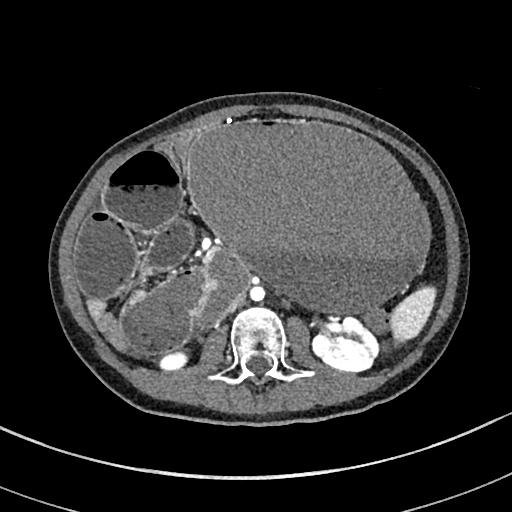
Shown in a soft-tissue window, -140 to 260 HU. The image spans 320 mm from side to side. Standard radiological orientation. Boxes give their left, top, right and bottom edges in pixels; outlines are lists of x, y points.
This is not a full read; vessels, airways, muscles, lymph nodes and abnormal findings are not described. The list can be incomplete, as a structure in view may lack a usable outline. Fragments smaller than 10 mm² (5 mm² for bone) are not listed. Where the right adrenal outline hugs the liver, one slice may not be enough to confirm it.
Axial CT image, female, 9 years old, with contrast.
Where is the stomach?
Outline (247, 122) (263, 127) (324, 123) (347, 128) (372, 139) (397, 161) (425, 208) (430, 237) (419, 269) (390, 299) (372, 309) (353, 314) (331, 313) (304, 305) (267, 282) (209, 226) (196, 208) (190, 191) (187, 163) (190, 145) (209, 129); 135.4 cm².
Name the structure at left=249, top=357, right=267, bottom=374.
Spinal canal.
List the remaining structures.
Small intestine: outline (143, 150) (157, 152) (172, 164) (181, 187) (180, 216) (194, 230) (193, 244) (177, 266) (153, 273) (147, 269) (143, 259) (154, 236) (131, 228) (129, 231) (137, 248) (138, 263) (128, 283) (105, 303) (104, 310) (117, 318) (130, 296) (151, 291) (192, 267) (201, 265) (204, 270) (193, 336) (175, 349) (136, 356) (114, 347) (94, 324) (74, 273) (72, 256) (78, 229) (96, 205) (105, 183) (124, 161); 69.7 cm²
Large intestine: outline (201, 126) (205, 127) (197, 133) (189, 141) (187, 145) (185, 156) (186, 176) (185, 179) (182, 179) (179, 176) (173, 161) (164, 153) (154, 148) (153, 144) (162, 137) (176, 132); outline (386, 306) (389, 306) (391, 308) (389, 327) (394, 343) (394, 348) (391, 351) (382, 352) (380, 350) (380, 343) (378, 338) (364, 322) (362, 316) (368, 312); 7.7 cm²
Right kidney: left=160, top=351, right=187, bottom=370; 1.6 cm²
Duodenum: outline (220, 249) (230, 251) (241, 261) (249, 274) (250, 284) (215, 324) (209, 328) (203, 328) (196, 323) (196, 319) (203, 295) (206, 266) (212, 256); left=260, top=121, right=275, bottom=125; 10.7 cm²
Left kidney: outline (347, 317) (354, 318) (363, 325) (373, 335) (377, 343) (377, 355) (374, 361) (370, 366) (361, 371) (347, 371) (336, 368) (319, 357) (312, 347) (313, 339) (319, 334) (327, 336) (334, 343) (347, 339) (363, 344) (363, 339) (357, 333) (349, 331) (344, 327) (342, 323); 8.3 cm²
Spleen: outline (431, 282) (434, 284) (434, 301) (426, 321) (414, 337) (404, 341) (401, 344) (397, 344) (392, 327) (392, 316) (395, 309) (407, 297); 6.3 cm²
Bones: outline (251, 308) (264, 308) (275, 314) (281, 323) (285, 338) (284, 362) (290, 368) (310, 372) (310, 375) (303, 375) (291, 380) (272, 377) (267, 372) (273, 365) (273, 359) (265, 353) (256, 352) (251, 354) (245, 362) (251, 374) (241, 381) (230, 383) (213, 377) (221, 375) (233, 367) (232, 329) (234, 321) (240, 313)
Skin surface: outline (274, 91) (314, 94) (359, 108) (403, 131) (434, 160) (455, 194) (469, 242) (469, 281) (459, 323) (442, 354) (415, 384) (396, 398) (354, 415) (317, 423) (242, 427) (207, 425) (141, 411) (114, 393) (91, 371) (62, 329) (48, 276) (50, 241) (58, 217) (90, 167) (126, 136) (201, 100) (229, 94)